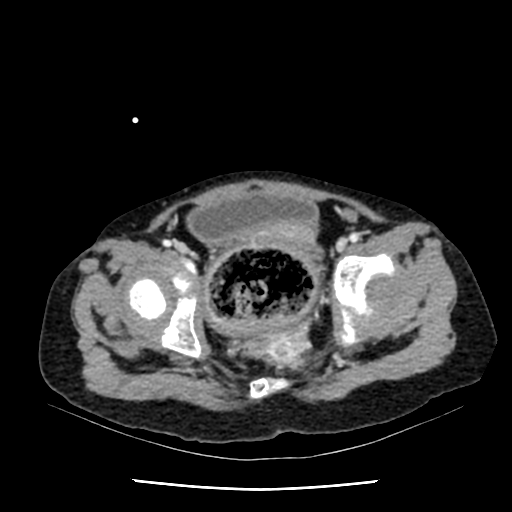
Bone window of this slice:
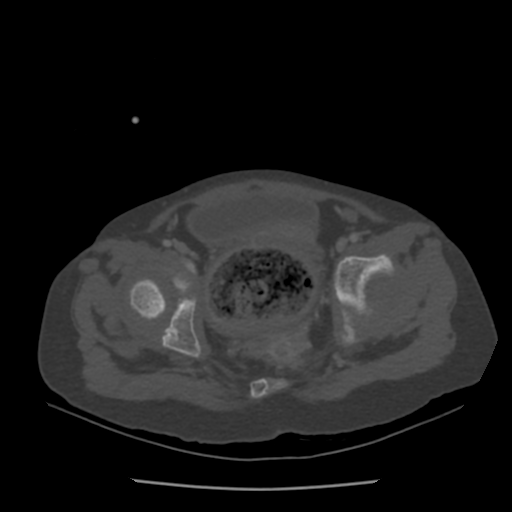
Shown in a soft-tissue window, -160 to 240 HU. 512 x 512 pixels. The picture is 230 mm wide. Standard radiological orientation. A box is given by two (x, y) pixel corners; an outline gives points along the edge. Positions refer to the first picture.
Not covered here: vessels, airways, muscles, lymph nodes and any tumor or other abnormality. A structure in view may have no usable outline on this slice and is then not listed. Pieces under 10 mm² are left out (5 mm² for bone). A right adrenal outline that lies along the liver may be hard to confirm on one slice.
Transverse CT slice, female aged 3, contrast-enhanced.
Structures:
| Organ or tissue | Where |
|---|---|
| Right femoral head | (129, 278)-(166, 319) |
| Urinary bladder | outline (264, 191) (288, 192) (311, 200) (318, 208) (318, 220) (312, 224) (271, 225) (227, 246) (208, 245) (195, 238) (186, 226) (186, 215) (198, 206) (232, 196) |
| Rectum | outline (254, 241) (276, 242) (304, 255) (317, 270) (319, 295) (311, 310) (294, 325) (254, 336) (223, 335) (211, 326) (204, 311) (205, 279) (219, 255) |
| Uterus and cervix | (256, 225)-(315, 251) |
| Other bones | (161, 298)-(200, 357); (173, 277)-(189, 292); (250, 378)-(283, 397); outline (380, 254) (385, 254) (389, 257) (393, 270) (391, 273) (375, 273) (365, 283) (363, 289) (365, 295) (364, 299) (366, 309) (370, 311) (368, 313) (358, 313) (353, 307) (342, 304) (336, 297) (334, 283) (337, 265) (346, 256) (373, 257); (342, 310)-(354, 342) |
| Skin surface | outline (252, 170) (290, 172) (368, 192) (407, 206) (432, 222) (466, 260) (491, 317) (493, 346) (480, 374) (467, 385) (380, 425) (341, 433) (295, 433) (261, 441) (225, 444) (195, 443) (131, 429) (87, 413) (62, 398) (44, 378) (39, 362) (39, 340) (46, 302) (59, 274) (112, 221) (126, 212) (201, 180) |